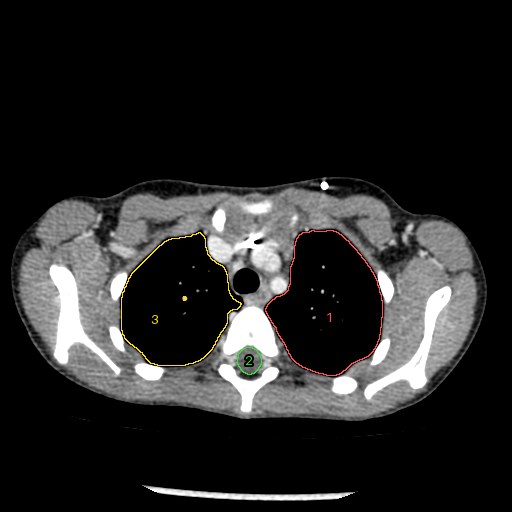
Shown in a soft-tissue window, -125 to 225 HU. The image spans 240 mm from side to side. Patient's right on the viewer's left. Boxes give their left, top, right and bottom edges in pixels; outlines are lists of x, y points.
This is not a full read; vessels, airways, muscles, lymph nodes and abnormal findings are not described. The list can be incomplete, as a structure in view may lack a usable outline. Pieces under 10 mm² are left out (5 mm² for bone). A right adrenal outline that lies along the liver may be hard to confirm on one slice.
CT, axial slice, 7 y, girl, IV and oral contrast given.
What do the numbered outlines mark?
1: left lung
2: spinal canal
3: right lung
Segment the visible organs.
| Structure | Location |
|---|---|
| Right lung | outline (198, 232) (205, 238) (207, 253) (224, 267) (229, 292) (241, 304) (227, 314) (225, 327) (212, 349) (200, 360) (185, 365) (150, 363) (122, 334) (122, 292) (131, 273) (164, 241) |
| Spinal canal | left=236, top=347, right=261, bottom=374 |
| Esophagus | left=253, top=283, right=269, bottom=302 |
| Left lung | outline (311, 230) (333, 230) (348, 240) (370, 267) (381, 294) (381, 327) (375, 348) (368, 356) (336, 375) (318, 373) (296, 363) (265, 311) (272, 299) (288, 289) (296, 238) |
| Skeleton | outline (53, 265) (64, 267) (73, 276) (76, 283) (78, 312) (82, 329) (87, 337) (119, 368) (118, 373) (99, 355) (81, 342) (74, 342) (67, 349) (68, 356) (65, 363) (61, 363) (54, 355) (60, 302) (58, 297) (59, 291) (49, 273); left=109, top=326, right=123, bottom=350; left=110, top=273, right=126, bottom=299; left=135, top=363, right=163, bottom=380; left=212, top=209, right=225, bottom=227; outline (222, 364) (230, 365) (235, 371) (235, 374) (240, 379) (247, 381) (254, 381) (260, 378) (263, 371) (268, 367) (274, 367) (278, 371) (273, 379) (266, 382) (255, 392) (252, 398) (251, 408) (249, 411) (243, 411) (241, 409) (241, 394) (234, 385) (224, 378) (219, 372) (219, 368); left=223, top=306, right=277, bottom=356; left=246, top=202, right=269, bottom=212; left=332, top=376, right=356, bottom=394; outline (446, 286) (450, 289) (451, 293) (447, 303) (437, 315) (434, 324) (424, 367) (425, 383) (421, 387) (413, 388) (406, 379) (402, 378) (385, 385) (368, 399) (364, 394) (368, 385) (397, 370) (413, 357) (424, 337) (426, 303) (434, 292); left=371, top=339, right=389, bottom=365; left=378, top=271, right=393, bottom=301 |
| Outer skin contour | outline (335, 176) (367, 181) (410, 210) (449, 220) (468, 238) (483, 268) (486, 298) (478, 329) (452, 371) (418, 402) (389, 415) (364, 421) (242, 419) (183, 407) (127, 403) (100, 395) (69, 380) (42, 357) (31, 341) (14, 302) (11, 261) (24, 231) (54, 204) (73, 196) (108, 195) (156, 179) (265, 186) |